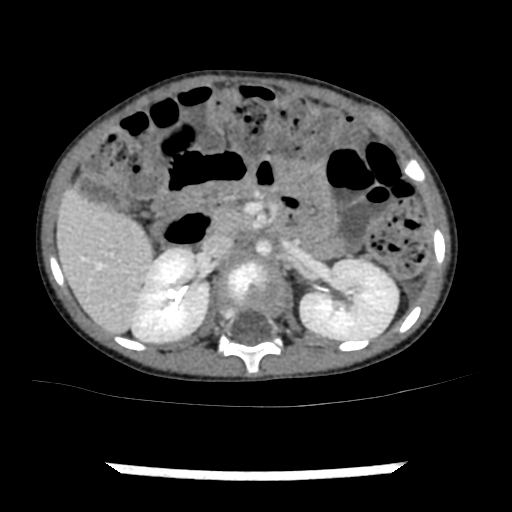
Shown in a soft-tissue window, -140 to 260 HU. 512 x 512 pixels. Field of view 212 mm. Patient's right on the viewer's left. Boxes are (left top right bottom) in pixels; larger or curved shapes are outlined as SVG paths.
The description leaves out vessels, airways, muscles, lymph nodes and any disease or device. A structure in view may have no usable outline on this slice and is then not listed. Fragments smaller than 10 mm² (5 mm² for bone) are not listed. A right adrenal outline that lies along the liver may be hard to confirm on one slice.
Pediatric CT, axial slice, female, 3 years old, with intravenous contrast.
On this slice:
The liver is at outline M66 189L92 205L136 223L150 246L151 259L135 298L129 326L124 332L111 333L100 326L84 309L66 279L56 244L58 211Z; area 15.6 cm². Large bowel: outline M235 82L268 84L339 108L363 121L369 136L360 146H337L311 160L272 154L251 157L233 146L211 151L195 142L169 160L161 159L165 170L157 191L150 201L130 211L95 203L78 190L73 173L80 159L122 116L181 90Z; outline M409 197L419 199L425 209L431 254L426 268L420 274L407 281H399L383 264L371 257L365 247V237L371 224L394 200Z; area 39.9 cm². Right kidney: outline M175 247L184 248L195 257L196 274L193 279L209 283L207 311L198 329L184 339L164 344L144 343L131 330L138 298L154 261L166 250Z; area 9.5 cm². Small bowel: outline M373 138L390 145L417 192L393 198L368 225L355 253L325 259L314 255L303 247L298 238L283 235L274 227L268 203L262 198L176 211L163 219L154 238L147 227L154 217L150 206L165 179L167 165L194 148L210 153L230 148L252 160L274 157L314 162L339 147L360 149Z; area 29.9 cm². Duodenum at (158 209 212 247); area 2.8 cm². Pancreas: (214 206 253 234); area 1.5 cm². Vertebral canal at (231 310 272 346). Left kidney at outline M349 258L367 260L377 265L389 275L399 291V304L390 323L375 337L355 340L327 337L308 328L300 318L299 302L307 293L322 291L337 302H348L352 298V294L332 271L336 262Z; area 9.6 cm². Bone: (50 259 63 284); (116 338 143 349); outline M222 337H225L230 342L248 347H253L263 342H273L276 339H279L281 343L279 345L278 353L265 354L259 360L257 364V369L255 371H250L242 358L237 355H225L221 351L220 340Z; (230 264 261 296); (340 340 367 351); (400 308 419 331); (405 160 423 180); (434 231 444 261). The body surface (skin) is at outline M213 70L296 74L334 84L387 109L425 153L449 198L456 226L457 255L453 279L443 305L426 330L406 348L372 365L333 375L246 382L183 381L144 373L113 359L82 338L58 312L42 281L35 244L38 207L54 164L70 142L106 112L166 80Z.